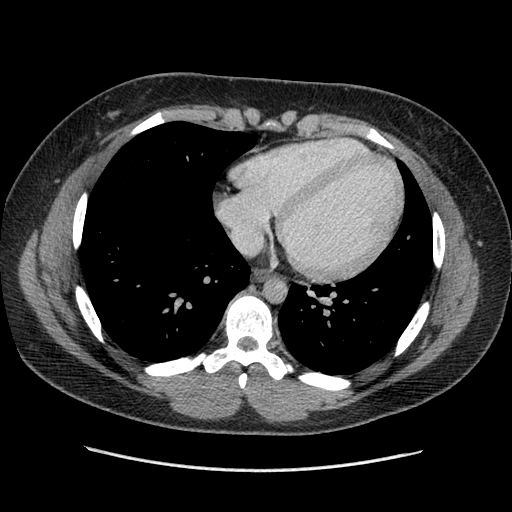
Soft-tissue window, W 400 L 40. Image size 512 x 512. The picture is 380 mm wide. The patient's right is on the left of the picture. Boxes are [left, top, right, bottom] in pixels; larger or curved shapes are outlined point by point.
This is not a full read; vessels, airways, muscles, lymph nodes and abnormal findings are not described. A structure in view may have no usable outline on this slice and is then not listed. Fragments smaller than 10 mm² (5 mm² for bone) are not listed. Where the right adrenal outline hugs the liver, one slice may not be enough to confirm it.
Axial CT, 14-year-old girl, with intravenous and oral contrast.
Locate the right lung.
Outline 169,122 188,122 222,132 242,132 253,139 252,147 223,168 211,190 213,215 249,267 249,277 247,284 228,301 219,322 203,344 186,355 149,361 129,353 104,328 84,278 82,235 90,195 110,161 139,134 with a hole 205,275 212,278 209,284 201,282 with a hole 171,291 180,293 193,307 186,310 182,306 175,316 170,312 162,314 165,307 173,305 173,300 167,296.
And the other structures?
Right breast: outline 160,78 175,80 180,85 175,95 165,103 94,137 76,132 76,125 86,109 105,95 141,80
Heart: outline 334,134 350,134 371,142 395,162 403,184 404,204 392,237 366,268 338,281 301,283 278,276 270,266 252,264 236,248 214,212 212,193 217,180 230,164 246,153 290,138
Spinal canal: [237, 337, 256, 349]
Esophagus: [253, 266, 271, 282]
Left lung: outline 400,162 419,187 431,219 431,267 419,301 397,340 367,366 352,373 325,373 313,369 298,360 287,347 278,315 294,284 304,288 305,293 321,305 321,314 328,318 335,311 336,285 361,274 388,247 400,227 406,203 406,189 398,167; [314, 286, 332, 295]
Left breast: outline 370,92 380,92 411,102 451,129 467,149 475,169 473,182 468,185 457,184 400,137 354,111 351,100 358,94
Bones: outline 84,194 86,197 86,203 81,230 81,238 77,246 74,246 72,233 74,214 78,202; outline 79,287 87,296 99,320 99,331 102,338 100,340 88,325 78,305 76,299 76,290; outline 157,113 161,115 161,118 163,120 162,122 141,131 133,132 138,125; outline 244,296 257,298 269,311 271,335 265,347 277,356 286,368 291,367 291,370 280,379 274,378 258,361 244,365 230,360 219,369 208,372 202,360 192,369 170,376 155,376 146,371 154,364 182,358 191,362 201,354 207,357 225,348 228,345 227,312 236,300 with a hole 245,335 254,338 259,347 253,351 238,348 237,341; [238, 374, 246, 387]; [300, 373, 348, 390]; outline 371,129 375,130 391,145 391,147 385,146 370,139 367,135; outline 426,303 428,305 428,311 422,326 410,343 400,353 396,354 398,341 400,337 418,310; [433, 214, 445, 266]
Skin surface: outline 165,72 368,86 413,100 453,126 485,165 510,219 510,294 499,329 476,365 453,386 420,405 362,425 315,435 225,435 159,427 79,401 38,376 20,354 1,293 1,219 10,189 37,146 73,110 122,82